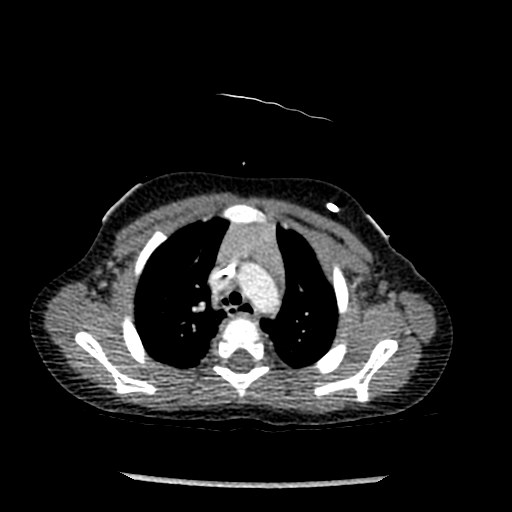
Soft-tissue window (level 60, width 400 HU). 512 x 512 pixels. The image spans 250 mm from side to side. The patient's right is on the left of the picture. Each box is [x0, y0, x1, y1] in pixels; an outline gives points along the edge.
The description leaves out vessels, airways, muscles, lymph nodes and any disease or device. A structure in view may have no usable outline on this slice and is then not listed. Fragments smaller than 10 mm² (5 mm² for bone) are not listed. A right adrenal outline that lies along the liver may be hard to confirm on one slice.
Axial CT, boy, younger than 2 years, with intravenous and oral contrast.
Anatomy:
Right lung: outline 214,219 223,220 226,227 205,279 209,298 208,301 200,299 194,302 190,311 197,315 209,306 214,313 222,314 215,332 207,341 205,352 193,362 180,365 160,361 144,346 136,324 136,293 140,280 151,256 175,233 191,224
Thymus: outline 233,221 242,223 268,222 274,226 276,243 284,272 284,284 282,286 266,265 256,257 237,254 228,257 222,262 216,260 222,239
Esophagus: [226, 300, 256, 316]
Vertebral canal: outline 236,349 246,350 251,355 252,366 251,369 246,373 235,373 230,369 228,365 228,358 230,354
Left lung: outline 279,228 297,232 310,245 331,285 337,307 335,335 329,348 316,361 300,367 286,363 278,355 262,327 263,320 273,319 277,315 285,290 284,263 277,239
Bone: outline 79,332 88,333 99,344 107,360 113,366 115,366 115,368 121,374 151,385 155,388 154,392 118,392 117,388 115,387 117,384 111,372 75,340 75,337; outline 126,318 129,319 139,337 144,354 143,363 139,362 131,355 130,351 125,344 125,340 123,337 123,323; outline 156,232 160,232 163,234 165,236 165,239 152,250 145,260 140,271 136,273 135,267 140,253; outline 215,366 227,368 237,374 246,374 254,368 262,366 267,367 268,370 253,380 244,389 244,393 240,395 234,386 215,371; outline 239,318 248,320 255,326 257,332 257,339 254,341 254,343 260,343 263,346 263,354 259,359 256,359 243,347 237,347 225,358 222,357 218,352 220,342 226,341 223,335 227,326 232,321; outline 237,205 244,205 256,210 262,214 263,220 253,220 249,222 233,221 224,214 226,210; outline 385,339 394,340 397,343 397,349 372,374 367,383 368,395 366,400 358,400 357,392 353,387 337,389 320,396 316,395 314,392 316,388 328,383 347,379 359,372 370,358 374,348; outline 340,344 343,344 345,346 345,352 338,365 329,372 321,372 316,367 319,360 330,350; outline 335,267 341,273 347,289 347,306 346,309 342,312 340,311 338,306 338,301 333,282 333,273
Body surface (skin): outline 174,172 311,178 333,184 353,197 434,287 445,304 451,321 451,350 431,390 416,404 398,413 310,426 272,425 248,420 165,420 113,413 93,407 65,390 50,373 34,344 30,330 34,301 50,281 85,253 106,213 121,196 144,181